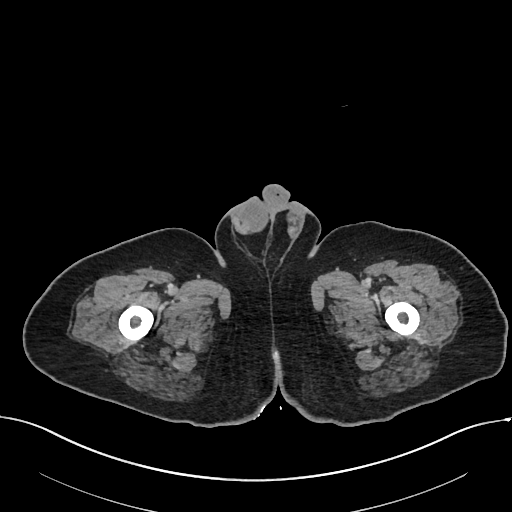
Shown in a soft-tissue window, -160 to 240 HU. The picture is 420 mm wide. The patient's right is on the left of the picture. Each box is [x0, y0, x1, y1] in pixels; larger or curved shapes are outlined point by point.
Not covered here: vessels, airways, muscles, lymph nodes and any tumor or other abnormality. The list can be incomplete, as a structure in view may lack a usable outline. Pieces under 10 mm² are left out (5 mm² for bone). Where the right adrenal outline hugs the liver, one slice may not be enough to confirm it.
Transverse CT slice, male aged 15, with contrast.
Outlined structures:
The gonads (testes) are at outline 253,197 258,198 264,204 268,213 267,222 260,231 249,230 244,225 242,220 244,208 247,202; [286, 212, 296, 222]. Skeleton at outline 134,305 146,308 152,314 153,322 148,331 143,336 138,339 132,340 128,339 122,334 118,326 118,321 120,316 129,307; outline 396,302 408,303 417,311 419,315 419,323 417,327 409,334 404,335 398,333 392,329 386,321 386,310. Outer skin contour at outline 274,185 310,210 326,231 359,222 378,222 436,236 462,252 491,285 509,323 509,340 501,368 486,379 384,421 349,427 320,423 305,417 281,397 275,397 248,421 201,427 168,421 87,395 51,379 32,364 22,341 24,324 42,293 69,266 121,242 165,228 179,228 209,239 229,210.